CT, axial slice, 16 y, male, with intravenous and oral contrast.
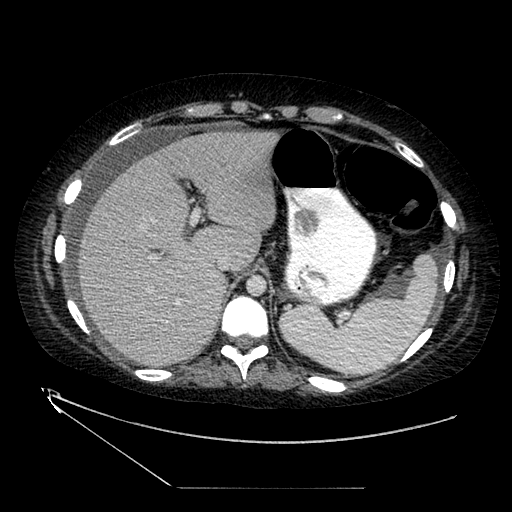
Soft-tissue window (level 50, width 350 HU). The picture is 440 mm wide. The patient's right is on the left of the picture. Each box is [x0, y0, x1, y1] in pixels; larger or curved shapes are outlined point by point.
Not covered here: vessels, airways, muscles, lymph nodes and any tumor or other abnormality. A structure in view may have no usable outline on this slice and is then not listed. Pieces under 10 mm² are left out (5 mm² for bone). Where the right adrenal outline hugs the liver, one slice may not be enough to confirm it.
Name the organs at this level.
Liver, spinal canal, stomach, spleen and large intestine.
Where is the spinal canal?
At [233, 335, 253, 351].
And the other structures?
Liver: outline 224,131 279,133 268,156 275,201 273,221 260,232 258,249 250,262 241,269 224,272 221,309 204,346 178,363 159,366 137,363 119,353 103,337 84,302 77,275 84,224 108,186 136,162 182,138
Stomach: outline 295,127 315,130 329,143 339,189 378,236 375,259 361,290 354,297 333,305 295,297 284,279 289,251 288,208 273,170 272,153 282,135
Spleen: outline 423,253 431,256 437,267 436,293 419,332 391,364 371,373 347,375 307,357 282,337 279,318 284,311 297,305 315,305 335,328 344,325 368,300 403,299 415,275 414,260
Large intestine: outline 362,145 389,150 432,179 437,190 438,207 432,223 424,232 404,234 394,231 385,217 365,210 347,193 341,177 342,161 347,152
Bones: [54, 235, 65, 262]; outline 76,179 78,179 81,182 81,188 75,199 70,203 66,203 63,200 66,189; outline 69,300 71,300 77,306 89,332 88,333 80,327 70,313 67,306; outline 129,126 133,126 130,129 133,132 136,130 137,131 113,145 110,144 109,142 115,135; [135, 369, 171, 381]; outline 225,345 229,345 235,348 242,355 248,354 254,348 260,345 264,345 268,351 265,355 256,358 250,362 247,367 246,377 244,379 237,364 232,359 221,352 222,348; [222, 297, 267, 336]; [308, 376, 345, 392]; outline 397,143 409,148 419,158 422,165 418,166 402,155 396,146; outline 428,328 431,329 431,333 425,342 409,357 401,361 407,349 413,341; [440, 202, 456, 227]; [443, 261, 454, 291]
Skin surface: outline 222,72 302,76 371,94 416,118 455,156 487,208 499,249 499,296 495,315 481,348 463,369 408,395 378,403 310,411 286,408 260,410 227,403 170,401 141,395 72,369 41,347 26,322 18,298 14,245 24,203 44,167 76,128 111,102 155,84